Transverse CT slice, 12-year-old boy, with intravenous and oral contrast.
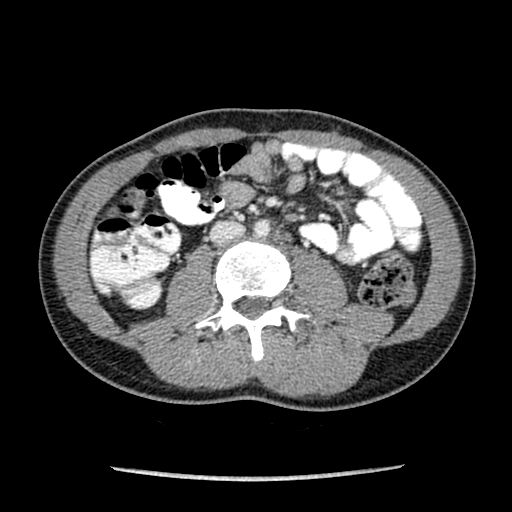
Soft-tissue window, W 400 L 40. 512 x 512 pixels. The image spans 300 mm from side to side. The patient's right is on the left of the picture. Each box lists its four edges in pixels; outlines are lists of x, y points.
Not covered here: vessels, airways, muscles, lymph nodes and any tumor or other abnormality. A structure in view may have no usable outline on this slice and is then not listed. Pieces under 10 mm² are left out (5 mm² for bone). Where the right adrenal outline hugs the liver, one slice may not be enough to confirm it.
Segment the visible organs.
- Large intestine: outline (143, 172) (151, 172) (159, 179) (156, 195) (145, 201) (143, 212) (155, 210) (170, 217) (182, 242) (166, 269) (157, 274) (162, 289) (160, 300) (145, 310) (137, 311) (118, 297) (105, 297) (95, 291) (88, 250) (99, 218); outline (391, 250) (402, 252) (413, 263) (412, 281) (417, 291) (416, 296) (410, 303) (373, 310) (358, 299) (357, 290) (363, 277) (378, 256)
- Small intestine: outline (266, 137) (289, 143) (353, 150) (389, 172) (407, 191) (420, 212) (422, 226) (418, 253) (412, 255) (395, 242) (390, 249) (362, 263) (345, 265) (322, 251) (300, 235) (298, 227) (305, 223) (324, 222) (333, 226) (344, 242) (351, 225) (361, 220) (356, 208) (366, 195) (350, 184) (341, 171) (326, 175) (319, 171) (314, 161) (307, 161) (305, 187) (289, 196) (284, 191) (288, 171) (280, 155) (272, 159) (275, 181) (270, 184) (252, 181) (258, 193) (244, 207) (223, 209) (210, 221) (196, 226) (181, 225) (165, 211) (157, 191) (164, 179) (160, 171) (164, 157) (226, 143) (238, 142) (248, 146)
- Bones: outline (245, 241) (278, 250) (289, 265) (290, 275) (285, 287) (274, 296) (242, 295) (231, 302) (231, 307) (250, 320) (280, 306) (308, 316) (296, 319) (293, 330) (283, 314) (278, 326) (265, 325) (260, 334) (263, 355) (258, 360) (251, 354) (251, 341) (244, 325) (235, 324) (225, 330) (221, 325) (215, 330) (210, 325) (196, 327) (202, 320) (216, 314) (223, 305) (223, 297) (215, 282) (216, 268) (221, 257) (230, 248)
- Skin surface: outline (218, 108) (295, 108) (344, 118) (385, 136) (409, 151) (450, 191) (465, 217) (473, 241) (473, 294) (454, 342) (416, 382) (378, 401) (337, 411) (302, 411) (252, 400) (198, 405) (168, 403) (140, 397) (106, 383) (77, 362) (61, 343) (42, 301) (38, 254) (44, 226) (62, 192) (83, 169) (110, 150) (182, 116)